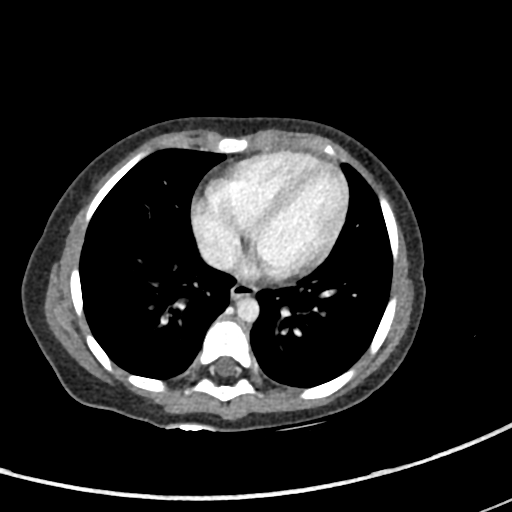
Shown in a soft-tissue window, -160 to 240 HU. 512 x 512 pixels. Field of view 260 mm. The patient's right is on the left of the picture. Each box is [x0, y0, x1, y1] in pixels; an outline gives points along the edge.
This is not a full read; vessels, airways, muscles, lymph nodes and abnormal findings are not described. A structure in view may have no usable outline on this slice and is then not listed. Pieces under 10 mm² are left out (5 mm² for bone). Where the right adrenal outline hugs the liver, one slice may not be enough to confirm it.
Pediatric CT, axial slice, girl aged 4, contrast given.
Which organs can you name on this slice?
Spinal canal, right lung, left lung, heart and esophagus.
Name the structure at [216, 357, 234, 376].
Spinal canal.
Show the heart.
Outline 278,150 307,152 334,165 347,184 345,213 331,248 314,269 279,283 242,282 233,273 213,266 203,257 192,224 192,201 204,177 221,162.
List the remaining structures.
- Right lung: outline 161,150 193,150 223,155 203,174 193,190 189,202 189,225 197,257 206,266 229,275 234,283 229,288 227,304 205,330 191,362 179,373 158,378 137,375 121,367 94,336 84,310 80,257 90,221 108,193 139,162 with a hole 146,279 159,281 164,287 154,288 145,282 with a hole 182,295 192,302 184,311 181,332 173,319 166,327 152,332 159,321 159,314
- Left lung: outline 345,164 365,180 379,203 391,251 389,295 369,345 352,365 317,385 288,385 269,377 252,349 250,332 260,315 257,294 265,289 296,286 327,258 348,212 350,189 342,169 with a hole 326,289 335,292 321,298 319,294 with a hole 284,305 292,314 282,319 279,309
- Esophagus: [231, 283, 254, 300]
- Bones: [70, 270, 82, 313]; outline 140,154 141,155 137,161 111,187 87,219 86,216 88,209 102,187 114,174 129,161; [87, 336, 111, 369]; [129, 376, 163, 391]; outline 203,380 211,382 216,387 233,387 239,381 245,380 252,387 253,392 243,393 230,399 221,400 204,391 198,391 194,389; outline 224,321 235,323 245,336 248,347 247,352 250,360 250,364 247,367 230,355 220,355 208,363 203,363 201,361 200,358 204,350 204,342 208,332 216,323; [219, 139, 246, 151]; outline 350,371 352,372 350,378 343,385 330,394 319,398 304,398 302,396 306,390 329,382; [325, 146, 333, 153]; outline 392,300 395,300 395,309 390,327 379,347 374,352 372,352 371,347 374,336 386,308; outline 382,200 384,200 388,205 396,225 398,243 397,252 395,256 390,242 390,236 382,210
- Skin surface: outline 194,116 289,117 327,124 369,149 388,168 407,196 423,246 423,312 401,364 385,383 358,404 315,423 292,429 215,433 157,427 75,399 63,387 34,339 22,308 22,281 30,256 63,193 94,158 119,140 159,122